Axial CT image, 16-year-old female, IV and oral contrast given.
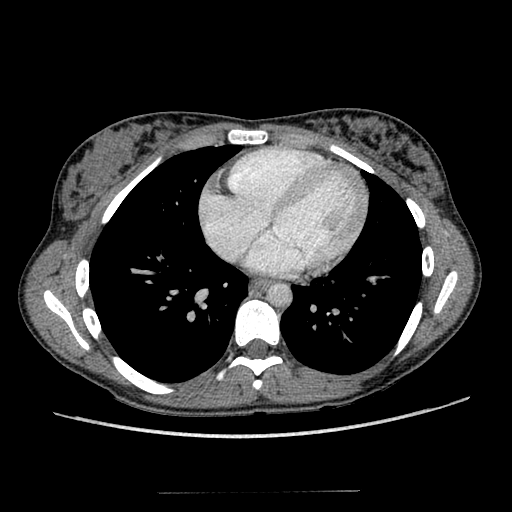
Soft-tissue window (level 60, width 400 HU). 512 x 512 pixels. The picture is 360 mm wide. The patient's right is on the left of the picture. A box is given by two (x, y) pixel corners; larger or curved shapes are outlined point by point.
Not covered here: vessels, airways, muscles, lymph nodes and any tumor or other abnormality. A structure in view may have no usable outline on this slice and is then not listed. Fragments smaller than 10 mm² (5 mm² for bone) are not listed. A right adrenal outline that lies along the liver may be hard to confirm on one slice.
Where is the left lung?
Outline (368, 175) (388, 186) (405, 204) (413, 219) (421, 249) (417, 292) (397, 339) (375, 362) (349, 373) (318, 369) (293, 354) (282, 333) (282, 316) (294, 301) (295, 287) (334, 283) (334, 274) (359, 238) (368, 217) with a hole (370, 273) (388, 277) (372, 286) (365, 280) with a hole (311, 303) (318, 307) (314, 313) (309, 310) with a hole (334, 306) (340, 313) (327, 316) (325, 313); area 73.9 cm².
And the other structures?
Right breast: outline (172, 112) (211, 114) (223, 121) (189, 129) (163, 143) (109, 188) (82, 219) (58, 225) (50, 223) (60, 170) (83, 141) (107, 126) (134, 116); area 37.3 cm²
Right lung: outline (224, 146) (237, 149) (203, 183) (197, 198) (197, 222) (206, 246) (245, 278) (245, 293) (235, 306) (231, 332) (215, 361) (184, 379) (153, 377) (123, 358) (102, 326) (90, 284) (92, 254) (117, 210) (148, 175) (186, 152) with a hole (160, 252) (165, 258) (161, 263) (154, 257) with a hole (131, 266) (157, 271) (152, 278) (154, 282) (145, 284) (141, 276) (131, 275) with a hole (173, 287) (180, 290) (177, 300) (160, 312) (159, 305) (165, 302) (167, 290) with a hole (200, 287) (210, 289) (208, 309) (199, 311) (196, 319) (189, 323) (185, 313) (191, 308) (192, 296); area 112.1 cm²
Heart: outline (266, 145) (315, 152) (351, 166) (359, 171) (367, 186) (367, 212) (353, 245) (338, 264) (311, 279) (281, 282) (250, 277) (214, 252) (202, 234) (198, 206) (208, 179) (241, 150); area 90.8 cm²
Vertebral canal: (246, 338)-(269, 357)
Esophagus: (252, 280)-(264, 290)
Left breast: outline (334, 108) (381, 112) (415, 130) (440, 162) (450, 194) (449, 215) (445, 216) (404, 178) (355, 147) (279, 119); area 32.4 cm²
Bone: outline (47, 290) (50, 291) (69, 312) (76, 331) (88, 345) (87, 349) (85, 349) (79, 344) (65, 320) (47, 306) (44, 300) (44, 292); (75, 260)-(88, 296); (83, 309)-(100, 337); outline (158, 158) (159, 161) (156, 165) (141, 178) (126, 194) (109, 219) (107, 221) (103, 221) (102, 218) (104, 212) (116, 195); outline (117, 357) (138, 373) (155, 383) (166, 387) (171, 391) (160, 394) (152, 393) (138, 387) (118, 371) (114, 363) (114, 358); (218, 373)-(222, 378); (228, 130)-(267, 145); outline (240, 356) (251, 360) (264, 360) (269, 357) (277, 356) (281, 358) (282, 361) (281, 363) (273, 364) (267, 367) (256, 375) (249, 367) (245, 365) (237, 364) (233, 366) (231, 364) (236, 358); (236, 300)-(278, 345); (253, 380)-(261, 388); outline (332, 145) (341, 148) (366, 163) (371, 167) (373, 171) (367, 171) (335, 153) (330, 149); outline (419, 303) (422, 307) (421, 315) (417, 325) (406, 344) (396, 353) (399, 340) (404, 328) (408, 322) (412, 311); outline (408, 199) (413, 201) (422, 211) (425, 220) (425, 223) (422, 227) (420, 227) (416, 223) (406, 202); (422, 247)-(434, 275); outline (451, 272) (456, 273) (457, 279) (455, 281) (453, 289) (447, 297) (441, 309) (438, 312) (435, 312) (434, 308) (436, 302) (444, 282)
Body surface (skin): outline (329, 108) (383, 112) (416, 130) (437, 155) (455, 206) (475, 244) (481, 267) (475, 303) (455, 334) (421, 366) (391, 386) (346, 405) (297, 413) (181, 417) (144, 411) (119, 401) (64, 367) (35, 339) (20, 312) (20, 279) (48, 227) (58, 175) (68, 157) (87, 138) (119, 120) (152, 112) (183, 110) (260, 119)